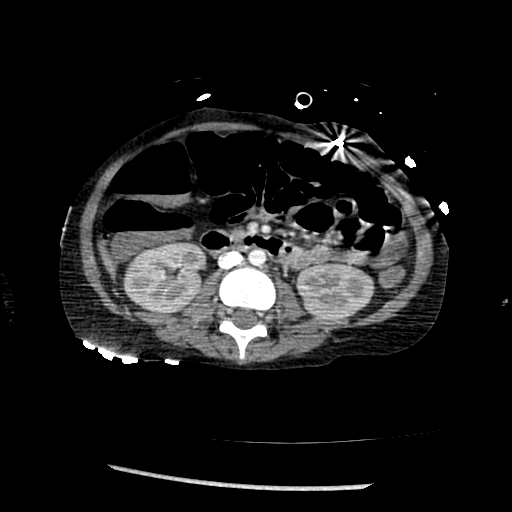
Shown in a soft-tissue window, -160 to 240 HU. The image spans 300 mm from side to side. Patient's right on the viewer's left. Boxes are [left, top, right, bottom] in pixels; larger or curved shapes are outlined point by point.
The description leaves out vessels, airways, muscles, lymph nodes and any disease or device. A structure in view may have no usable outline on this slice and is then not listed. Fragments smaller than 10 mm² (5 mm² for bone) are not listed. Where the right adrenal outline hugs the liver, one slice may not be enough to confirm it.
CT, axial slice, girl, 6 years old, IV and oral contrast given.
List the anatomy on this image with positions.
| Organ or tissue | Where |
|---|---|
| Liver | outline 97,234 106,243 107,250 115,267 114,280 112,280 109,277 102,262 97,244 |
| Pancreas | [232, 227, 245, 237] |
| Duodenum | outline 211,229 223,230 229,233 236,240 239,240 248,234 267,235 283,240 284,243 281,248 281,257 276,258 259,248 241,249 237,247 227,249 219,256 212,257 210,253 202,248 200,244 201,235 |
| Small intestine | outline 276,165 294,179 339,196 381,186 404,213 408,253 398,261 377,268 326,260 288,269 279,263 285,257 287,243 305,249 317,243 344,247 341,233 317,233 262,219 251,219 237,225 217,225 210,221 208,213 214,200 249,193 253,189 252,174 258,168 266,172 |
| Large intestine | outline 206,129 223,134 256,131 281,140 289,138 366,172 375,178 375,183 354,192 336,193 328,187 292,175 274,163 267,169 259,165 252,171 248,190 209,197 192,175 189,197 176,208 193,220 195,227 191,237 186,241 175,240 145,247 123,261 116,261 111,240 101,235 109,231 101,224 101,217 113,200 109,186 113,175 133,155 150,146 183,139 189,131; [378, 265, 405, 288] |
| Right kidney | outline 179,242 194,244 203,253 205,265 197,271 200,278 199,290 179,311 155,312 138,305 124,290 124,277 130,264 145,250 |
| Left kidney | outline 321,264 347,265 367,274 374,287 370,299 354,313 335,320 324,319 307,311 304,299 298,289 298,276 304,269 |
| Bones | outline 224,321 230,321 241,330 247,330 259,324 265,327 266,334 264,336 256,336 252,338 246,344 244,348 244,355 241,358 240,349 235,338 230,334 221,331 219,328; [220, 270, 274, 309] |
| Skin surface | outline 203,106 349,126 366,134 405,171 435,208 447,245 447,276 441,306 433,324 418,341 393,353 348,355 314,367 230,369 190,361 123,361 95,351 78,338 64,312 58,278 62,228 74,199 88,177 123,144 155,124 |